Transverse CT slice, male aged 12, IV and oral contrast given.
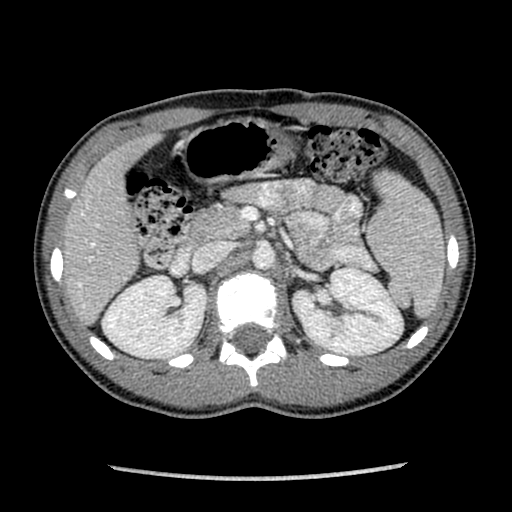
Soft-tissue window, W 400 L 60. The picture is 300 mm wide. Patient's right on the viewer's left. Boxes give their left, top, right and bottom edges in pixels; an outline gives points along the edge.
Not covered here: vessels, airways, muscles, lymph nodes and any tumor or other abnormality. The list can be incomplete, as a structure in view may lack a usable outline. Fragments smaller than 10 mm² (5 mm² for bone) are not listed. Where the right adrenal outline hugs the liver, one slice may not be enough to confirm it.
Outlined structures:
[{"structure": "vertebral canal", "location": ["left=233, top=325, right=268, bottom=351"]},
{"structure": "liver", "location": ["outline (156, 132) (165, 134) (163, 140) (151, 147) (123, 177) (140, 266) (106, 304) (98, 319) (86, 326) (74, 309) (64, 276) (64, 234) (68, 213) (97, 161) (134, 138)"]},
{"structure": "spleen", "location": ["outline (382, 166) (396, 170) (417, 187) (434, 206) (440, 219) (444, 244) (443, 281) (435, 307) (422, 319) (416, 317) (411, 305) (401, 308) (395, 303) (388, 290) (390, 276) (366, 241) (366, 226) (380, 201) (371, 179)"]},
{"structure": "stomach", "location": ["outline (239, 116) (267, 118) (289, 129) (302, 143) (297, 159) (283, 168) (250, 179) (216, 184) (195, 181) (182, 162) (187, 137) (203, 124) (218, 125)"]},
{"structure": "pancreas", "location": ["left=190, top=205, right=252, bottom=242"]},
{"structure": "duodenum", "location": ["left=167, top=243, right=192, bottom=278"]},
{"structure": "small bowel", "location": ["outline (297, 178) (311, 178) (320, 185) (337, 185) (343, 191) (357, 195) (363, 204) (359, 217) (361, 239) (380, 268) (378, 272) (337, 264) (316, 271) (297, 258) (282, 219) (256, 205) (225, 201) (219, 193) (223, 188) (239, 184)"]},
{"structure": "large bowel", "location": ["outline (132, 169) (144, 170) (150, 176) (168, 181) (184, 193) (195, 208) (187, 237) (175, 246) (167, 266) (163, 269) (149, 267) (142, 260) (124, 182) (126, 174)", "outline (315, 124) (324, 124) (334, 130) (369, 128) (383, 139) (389, 154) (382, 162) (360, 171) (345, 181) (318, 181) (308, 168) (310, 159) (304, 150) (308, 141) (306, 130)"]},
{"structure": "right kidney", "location": ["outline (155, 275) (167, 276) (175, 289) (169, 299) (167, 314) (182, 306) (190, 284) (201, 285) (206, 299) (203, 321) (192, 343) (173, 357) (151, 360) (131, 355) (117, 347) (104, 333) (101, 321) (110, 304) (124, 289)"]},
{"structure": "left kidney", "location": ["outline (345, 267) (372, 275) (403, 318) (404, 328) (400, 337) (389, 347) (370, 355) (353, 357) (313, 342) (292, 308) (292, 294) (306, 288) (315, 296) (319, 309) (336, 316) (348, 312) (349, 309) (339, 303) (327, 288) (330, 274)"]},
{"structure": "bone", "location": ["left=50, top=248, right=62, bottom=280", "left=65, top=189, right=75, bottom=198", "left=90, top=337, right=113, bottom=359", "left=169, top=354, right=193, bottom=368", "outline (246, 273) (257, 274) (269, 280) (273, 286) (276, 295) (275, 313) (272, 320) (274, 325) (267, 328) (251, 321) (239, 324) (231, 332) (224, 332) (220, 329) (223, 324) (216, 303) (219, 287) (225, 281)", "outline (275, 336) (280, 339) (285, 350) (285, 356) (281, 356) (279, 361) (275, 363) (270, 362) (260, 366) (256, 370) (255, 375) (257, 384) (254, 386) (250, 384) (249, 376) (243, 367) (237, 364) (229, 365) (224, 361) (222, 362) (220, 360) (224, 341) (232, 345) (235, 348) (236, 352) (252, 361) (266, 350) (267, 344)", "left=320, top=353, right=348, bottom=366", "left=407, top=326, right=427, bottom=348", "left=447, top=236, right=458, bottom=267"]},
{"structure": "body surface (skin)", "location": ["outline (225, 88) (293, 88) (344, 93) (380, 102) (411, 119) (440, 149) (455, 172) (467, 201) (475, 239) (471, 288) (461, 317) (444, 347) (407, 387) (393, 397) (371, 407) (327, 419) (289, 417) (257, 408) (208, 419) (179, 419) (128, 405) (105, 392) (72, 360) (52, 332) (38, 297) (33, 251) (42, 198) (61, 160) (88, 130) (112, 114) (180, 94)"]}]